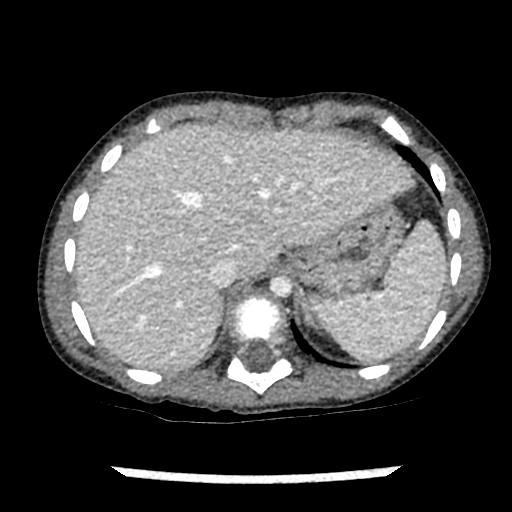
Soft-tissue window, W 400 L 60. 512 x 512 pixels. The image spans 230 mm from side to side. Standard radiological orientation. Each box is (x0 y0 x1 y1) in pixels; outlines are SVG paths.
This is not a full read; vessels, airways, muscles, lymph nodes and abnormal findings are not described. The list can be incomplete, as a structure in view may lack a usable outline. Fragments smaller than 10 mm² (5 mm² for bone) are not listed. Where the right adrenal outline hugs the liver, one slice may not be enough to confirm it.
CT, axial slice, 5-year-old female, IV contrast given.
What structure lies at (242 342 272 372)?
Spinal canal.
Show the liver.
Outline M188 124L303 131L350 138L396 160L410 172L415 185L314 243L283 249L269 267L249 277L238 278L239 264L234 258H214L206 268V275L218 289L220 303L216 330L208 349L186 367H139L109 352L90 326L78 288L76 239L96 192L114 166L150 140Z.
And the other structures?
- Left lung: outline M401 148L407 149L414 154L415 157L426 168L428 173V179L414 166L409 159H407L401 153Z
- Spleen: outline M422 219L432 223L443 248L445 279L437 306L419 335L402 351L380 360L354 357L322 325L309 296L344 300L377 290L413 227Z
- Stomach: outline M387 202L392 203L403 217L404 238L375 287L350 297L331 298L302 281L287 266L283 259L285 251L314 245Z
- Large intestine: (400 190 420 204)
- Left adrenal gland: (300 294 321 330)
- Bones: (64 239 75 271); (71 302 94 344); (73 192 89 221); (101 145 121 171); (127 369 161 384); (147 119 160 133); outline M234 358H237L244 369L249 373L260 374L268 372L273 365L281 359L286 360L290 364L291 371L287 375L273 382L261 393H259L247 384L228 377V368Z; (236 300 279 339); (359 365 389 379); (382 117 409 144); (419 311 445 349); (430 164 445 191); (447 209 460 238); (450 253 461 284)
- Skin surface: outline M193 91L259 96L327 91L370 94L410 113L451 155L471 185L483 212L489 235L490 268L474 311L447 347L423 370L389 393L355 405L242 415L139 401L86 379L57 355L42 325L37 275L44 229L61 188L90 148L129 112L162 96Z